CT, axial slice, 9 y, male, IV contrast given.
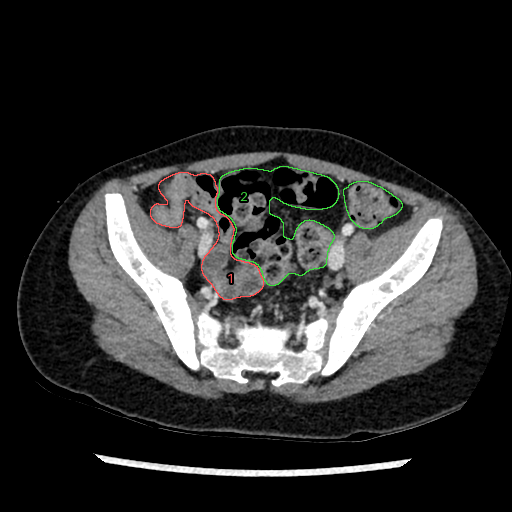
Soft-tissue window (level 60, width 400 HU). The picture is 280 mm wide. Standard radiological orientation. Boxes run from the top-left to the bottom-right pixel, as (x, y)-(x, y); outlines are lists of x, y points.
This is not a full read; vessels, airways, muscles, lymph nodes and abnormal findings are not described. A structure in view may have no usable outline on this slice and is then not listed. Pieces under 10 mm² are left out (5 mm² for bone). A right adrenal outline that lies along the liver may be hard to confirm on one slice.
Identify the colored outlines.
1: small intestine
2: large intestine
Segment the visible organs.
Small intestine: outline (178, 172) (194, 175) (206, 173) (213, 177) (217, 187) (216, 209) (229, 219) (234, 228) (230, 253) (237, 260) (257, 266) (263, 279) (262, 288) (255, 294) (223, 299) (203, 275) (202, 260) (219, 234) (216, 222) (207, 213) (186, 200) (180, 226) (161, 225) (151, 218) (150, 209) (154, 204) (167, 203) (158, 189) (159, 182)
Large intestine: outline (279, 166) (327, 176) (336, 184) (339, 194) (332, 206) (322, 209) (295, 207) (274, 197) (269, 201) (269, 212) (283, 222) (285, 237) (291, 239) (298, 225) (309, 219) (323, 224) (334, 234) (323, 267) (310, 269) (302, 275) (289, 273) (278, 284) (269, 285) (257, 264) (232, 253) (236, 228) (232, 220) (219, 210) (217, 197) (222, 175) (243, 168) (270, 171); (343, 181)-(402, 228)
Skeleton: outline (107, 193) (121, 195) (135, 241) (149, 262) (181, 282) (190, 309) (198, 361) (207, 348) (198, 337) (197, 322) (202, 313) (219, 324) (215, 340) (223, 350) (240, 347) (240, 330) (260, 326) (285, 331) (287, 336) (282, 346) (295, 354) (306, 349) (306, 327) (323, 318) (327, 328) (322, 346) (315, 351) (321, 357) (319, 370) (300, 383) (291, 381) (276, 386) (272, 381) (280, 376) (278, 371) (243, 369) (240, 375) (247, 381) (240, 383) (215, 375) (202, 363) (196, 369) (189, 367) (176, 353) (147, 294) (113, 254) (107, 229); outline (432, 218) (440, 219) (442, 227) (428, 268) (414, 284) (378, 312) (347, 359) (332, 373) (322, 374) (328, 361) (330, 339) (344, 300) (355, 287) (390, 268) (424, 224)
Outer skin contour: outline (235, 125) (314, 128) (350, 136) (441, 187) (475, 218) (510, 265) (510, 298) (487, 363) (470, 394) (457, 409) (400, 432) (357, 435) (333, 442) (262, 439) (228, 433) (184, 433) (117, 413) (57, 387) (37, 370) (20, 336) (18, 289) (28, 255) (57, 208) (82, 181) (109, 166) (192, 134)